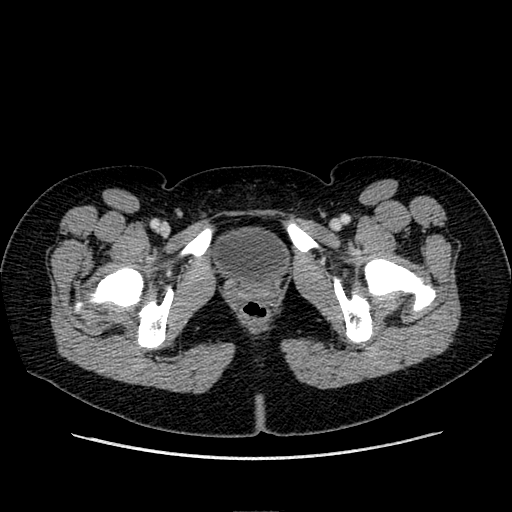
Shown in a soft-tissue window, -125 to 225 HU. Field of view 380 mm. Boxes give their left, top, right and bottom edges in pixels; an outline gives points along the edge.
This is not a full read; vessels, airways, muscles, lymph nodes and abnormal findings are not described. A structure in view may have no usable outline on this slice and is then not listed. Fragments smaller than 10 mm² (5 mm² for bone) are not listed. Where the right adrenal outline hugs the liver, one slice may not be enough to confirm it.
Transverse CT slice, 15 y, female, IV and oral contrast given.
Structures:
Bladder: outline (246, 227) (261, 228) (271, 232) (287, 248) (287, 269) (281, 282) (274, 287) (262, 289) (239, 287) (228, 282) (214, 266) (212, 254) (218, 238) (230, 230)
Rectum: left=239, top=298, right=270, bottom=326
Head of the right femur: left=96, top=268, right=142, bottom=306
Head of the left femur: outline (376, 259) (387, 260) (413, 273) (421, 285) (427, 286) (433, 290) (434, 296) (432, 300) (425, 307) (417, 308) (417, 295) (413, 291) (396, 289) (385, 294) (372, 292) (365, 276) (365, 268) (368, 263)
Remaining bones: outline (169, 289) (173, 292) (173, 297) (166, 319) (165, 337) (163, 341) (155, 347) (150, 348) (142, 346) (138, 342) (138, 328) (141, 319) (139, 313) (142, 308) (151, 301) (154, 301) (155, 304) (159, 306); outline (205, 229) (208, 229) (210, 231) (210, 239) (205, 251) (200, 256) (197, 256) (191, 252) (183, 253) (185, 247); outline (291, 224) (295, 224) (300, 229) (303, 230) (316, 244) (304, 252) (301, 251) (294, 244) (288, 231) (288, 227); outline (337, 280) (348, 300) (350, 300) (355, 294) (364, 299) (368, 304) (368, 311) (372, 323) (372, 334) (364, 341) (356, 342) (350, 339) (346, 334) (346, 324) (343, 312) (334, 291) (334, 283)
Body surface (skin): outline (360, 156) (408, 158) (441, 168) (472, 192) (499, 234) (511, 266) (509, 297) (491, 352) (462, 376) (383, 417) (346, 429) (287, 437) (266, 434) (197, 437) (144, 427) (96, 409) (38, 378) (27, 368) (2, 297) (0, 261) (24, 213) (55, 183) (86, 170) (122, 165) (153, 168) (171, 182) (228, 166) (284, 166) (325, 176) (340, 162)